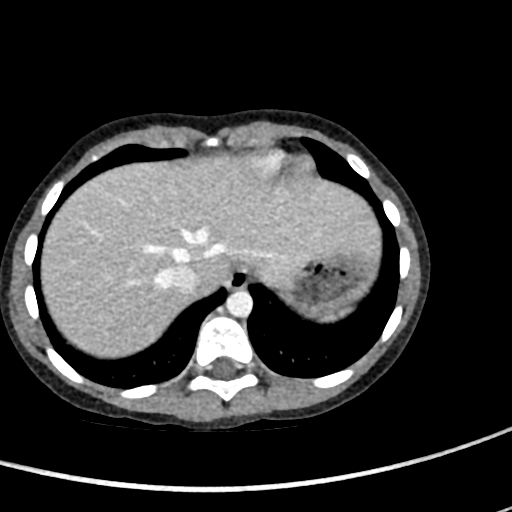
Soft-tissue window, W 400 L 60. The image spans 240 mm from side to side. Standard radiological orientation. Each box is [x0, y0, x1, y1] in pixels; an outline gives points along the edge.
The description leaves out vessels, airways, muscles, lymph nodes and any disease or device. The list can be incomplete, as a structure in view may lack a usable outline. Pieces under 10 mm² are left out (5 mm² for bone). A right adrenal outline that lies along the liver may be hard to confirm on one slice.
CT, axial slice, girl, 5 years old, with contrast.
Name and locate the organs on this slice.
Liver at outline 222,155 246,158 254,177 265,185 300,176 319,178 356,194 367,204 379,227 379,253 370,261 341,256 312,259 288,289 270,282 251,266 236,262 225,269 218,287 202,296 197,291 197,272 187,265 179,265 172,278 175,287 187,296 187,300 151,343 127,355 105,357 85,351 71,342 50,315 41,281 45,241 63,205 90,180 115,168 144,163 178,163. Right lung at outline 221,290 224,291 223,300 214,305 200,321 193,350 187,362 176,373 168,373 161,378 130,387 110,382 103,383 81,373 55,347 44,321 45,315 61,344 74,354 99,364 113,364 142,355 159,344 188,309; outline 124,146 142,146 151,150 180,151 181,154 172,157 163,157 161,159 137,159 135,161 128,161 102,169 82,181 60,201 60,197 64,189 84,170 92,164 99,162 115,150. Spinal canal at [213, 360, 235, 380]. Esophagus at [227, 265, 248, 289]. Left lung: outline 305,139 318,142 334,152 367,183 393,229 398,252 395,301 377,338 364,353 344,367 309,377 275,371 258,354 248,330 254,309 251,287 260,286 267,295 267,303 279,309 294,327 304,326 308,331 315,327 334,328 350,320 378,286 385,264 386,244 384,228 374,206 356,189 325,177 314,155 304,144. Heart: [249, 148, 316, 183]. Stomach: outline 322,258 340,258 367,264 379,259 379,264 370,288 361,298 314,317 308,317 286,301 284,296 292,289 306,266. The spleen is at [316, 305, 355, 322]. Bones at [24, 235, 37, 264]; [25, 286, 37, 318]; [41, 182, 62, 214]; outline 49,348 60,356 73,369 82,379 80,382 76,382 64,375 52,363 48,356 47,351; [121, 385, 155, 398]; outline 247,374 253,375 257,380 256,383 254,385 243,387 238,390 228,400 224,399 210,389 192,389 190,387 192,381 198,376 203,376 211,380 229,381 241,378; [196, 317, 252, 366]; [314, 370, 352, 388]; [347, 154, 369, 177]; [382, 306, 401, 340]; [384, 200, 400, 225]; [400, 248, 410, 277]. The skin surface is at outline 254,109 306,112 343,127 386,167 407,194 427,241 429,283 423,308 403,350 375,382 331,410 311,417 264,421 226,431 198,432 105,417 68,403 31,371 1,327 1,245 26,201 79,139 108,122 147,113 208,115.